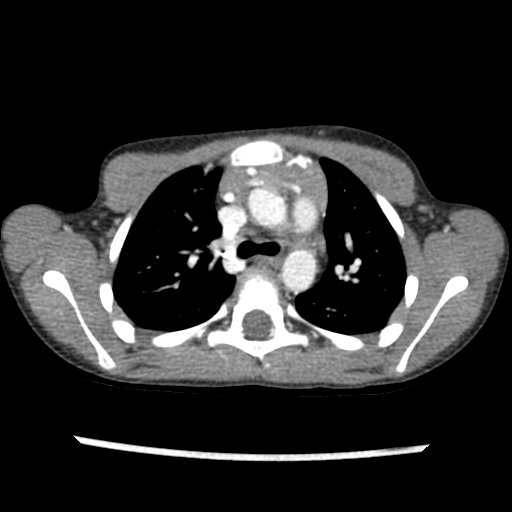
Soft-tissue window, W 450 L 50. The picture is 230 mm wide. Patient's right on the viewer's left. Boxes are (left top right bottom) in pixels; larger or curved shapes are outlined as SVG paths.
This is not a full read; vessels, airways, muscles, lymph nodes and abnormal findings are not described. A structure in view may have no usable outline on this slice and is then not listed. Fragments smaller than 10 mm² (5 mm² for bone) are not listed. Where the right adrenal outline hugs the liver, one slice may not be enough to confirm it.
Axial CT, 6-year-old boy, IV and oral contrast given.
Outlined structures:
Right lung: outline M192 166L200 167L205 174L216 168L220 170L214 203L221 230L207 247L213 258L220 260L223 269L234 276L235 282L217 310L195 325L175 330L141 327L127 315L114 296L113 278L120 254L130 228L151 194L165 179Z with a hole M197 248L201 250L199 258L190 268L187 258Z
Spinal canal: (243 312 271 338)
Esophagus: (260 257 283 267)
Thymus: outline M314 163H317L321 167L325 179L326 202L325 207L322 210L320 209L316 193L312 189L294 181L277 176L268 175L263 170L265 166H291L303 170Z
Left lung: outline M322 158L343 165L361 181L401 247L405 263L403 293L385 324L375 331L355 334L332 331L308 321L296 309V297L312 288L330 265L323 232L328 188L320 162Z with a hole M356 258L361 261L359 269L350 280H340L333 272V265H347Z
Bones: outline M50 270L58 271L66 279L83 322L91 334L111 358L115 364L113 367L106 368L99 363L98 353L81 325L75 308L69 300L60 291L44 283L43 275Z; (99 283 112 312); (109 217 131 261); (112 320 134 342); outline M223 305H225L226 307V313L223 316L207 323L203 328L204 330L199 336L195 334L192 335L180 344L171 347L158 346L153 342L154 338L162 334L185 330L209 321L220 310Z; outline M251 275H259L273 285L277 294V302L282 309L284 328L292 334L305 336L307 338L305 345L297 343L281 346L265 353L260 358L230 344L210 345L208 343V335L211 332L226 331L231 326L234 307L239 300L244 283Z with a hole M255 308L262 309L272 319L275 326L272 329L273 337L270 340L249 341L242 337V318L246 312Z; (231 141 282 165); (289 308 298 317); (316 328 362 350); outline M377 194L382 196L397 214L403 227L402 236L396 231L383 211L376 197Z; (379 323 402 346); outline M458 275L463 276L467 280L468 282L466 287L460 292L450 297L440 307L427 329L413 346L407 358L404 369L402 371H398L396 368L402 356L421 331L436 307L442 296L446 284L451 278Z; (405 275 418 306)
Skin surface: outline M314 124L348 126L385 138L410 158L435 194L485 211L510 236V268L486 320L455 355L421 376L400 383L359 389L308 390L176 387L113 381L85 372L53 352L26 321L1 279V220L14 210L32 204L65 210L85 205L96 190L104 161L125 144L173 135Z